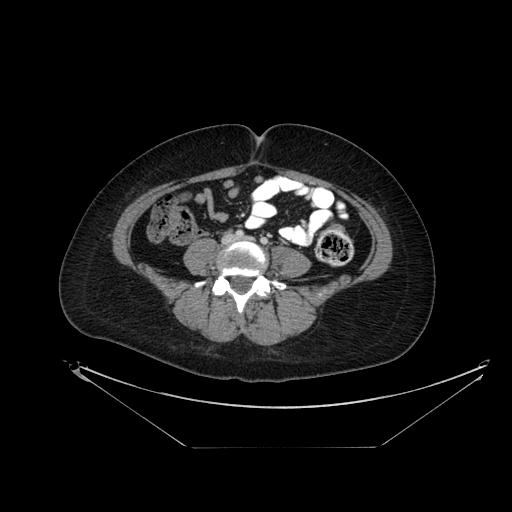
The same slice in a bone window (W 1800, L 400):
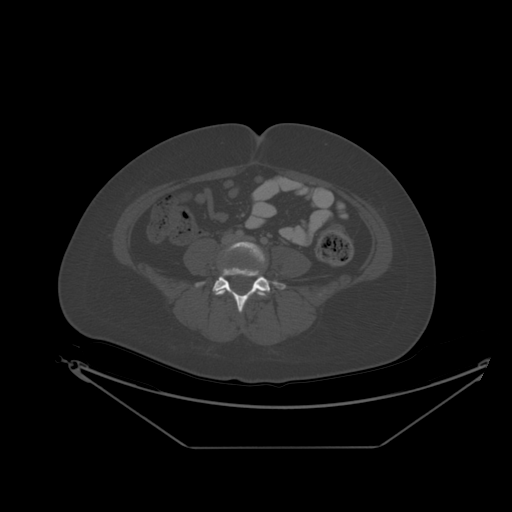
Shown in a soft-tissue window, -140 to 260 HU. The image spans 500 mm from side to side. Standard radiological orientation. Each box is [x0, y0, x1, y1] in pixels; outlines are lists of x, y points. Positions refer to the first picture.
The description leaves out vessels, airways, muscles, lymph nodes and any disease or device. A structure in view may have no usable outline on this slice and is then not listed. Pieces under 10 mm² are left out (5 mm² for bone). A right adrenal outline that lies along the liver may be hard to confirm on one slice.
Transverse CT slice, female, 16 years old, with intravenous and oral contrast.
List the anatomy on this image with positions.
- Large bowel: outline 168,194 173,194 175,203 178,206 186,207 196,224 201,229 208,231 211,234 181,245 175,244 167,238 158,243 152,242 148,237 146,229 151,210 157,201; outline 330,224 342,225 347,231 353,245 353,255 351,259 345,264 336,266 330,265 318,259 315,255 314,247 318,234 322,229
- Small bowel: outline 181,192 189,192 191,193 191,197 186,201 179,201 177,199 177,195; outline 204,185 207,185 211,190 214,210 218,213 224,213 229,215 229,219 226,222 222,223 218,217 210,217 208,205 205,199 200,203 194,201 194,198 198,194 202,193 202,187; outline 230,178 236,184 243,183 245,185 245,187 240,192 232,197 229,195 229,190 231,187 226,186 223,183 225,180; outline 277,175 297,180 307,186 326,188 347,203 347,211 351,218 348,221 336,218 325,223 317,231 311,245 307,248 291,244 278,234 277,229 280,226 289,225 296,229 300,226 303,231 309,214 320,208 314,204 311,197 305,199 298,191 283,191 279,188 261,200 264,204 271,206 275,213 264,217 263,225 248,228 244,224 252,215 252,209 247,198 257,186 251,181 252,178 258,176 265,179
- Bone: [196, 282, 203, 286]; outline 220,276 222,276 227,281 229,287 233,291 240,295 246,293 252,287 253,283 259,276 263,276 268,281 270,289 269,291 266,291 264,293 265,295 263,296 259,295 256,292 251,294 244,303 242,310 238,311 236,302 231,293 226,290 222,294 217,295 212,290 214,283; outline 233,267 237,267 240,269 257,270 258,272 256,275 251,276 242,274 224,275 223,270 225,268 231,269; outline 238,241 248,241 255,244 263,254 263,261 259,260 249,250 243,250 239,248 231,249 230,247; [273, 281, 285, 289]
- Body surface (skin): outline 218,124 240,124 255,132 277,124 304,124 320,128 357,145 394,176 423,222 435,266 435,293 429,320 405,353 387,363 347,373 249,383 238,379 213,379 183,371 121,345 89,337 68,321 58,295 60,267 72,236 95,196 127,164 157,144 191,130